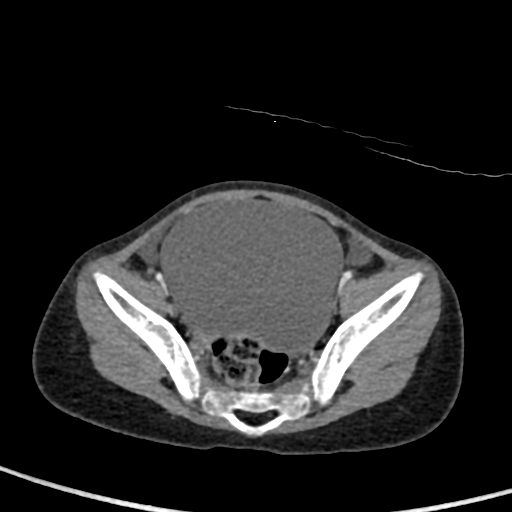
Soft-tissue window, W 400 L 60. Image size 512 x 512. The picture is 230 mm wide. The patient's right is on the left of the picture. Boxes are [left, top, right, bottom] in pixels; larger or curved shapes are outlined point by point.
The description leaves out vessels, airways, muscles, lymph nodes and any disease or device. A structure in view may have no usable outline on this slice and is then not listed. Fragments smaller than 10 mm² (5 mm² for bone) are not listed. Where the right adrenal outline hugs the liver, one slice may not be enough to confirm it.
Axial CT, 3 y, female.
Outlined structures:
| Structure | Location |
|---|---|
| Small intestine | outline 167,223 169,224 169,226 156,247 157,266 145,264 138,257 136,251 |
| Urinary bladder | outline 230,198 255,198 300,208 323,220 337,236 343,259 331,314 324,331 306,347 276,349 241,331 198,335 192,332 178,308 160,266 162,242 186,212 209,202 |
| Large intestine | [208, 333, 263, 387] |
| Rectum | [257, 347, 291, 386] |
| Bones | outline 97,274 113,280 175,329 189,350 198,374 197,393 193,397 187,398 179,391 169,371 153,350 108,305 98,287; outline 212,391 227,394 271,394 281,396 301,394 307,398 309,408 305,414 299,417 286,419 265,431 251,433 239,429 225,417 211,414 204,409 204,396 with a hole 236,409 249,411 275,409 278,415 269,422 254,427 239,420 233,412; outline 416,274 420,277 419,281 403,310 358,353 344,371 330,397 325,401 319,399 314,393 312,376 326,345 337,329 396,284 |
| Skin surface | outline 234,180 275,182 311,192 383,234 420,250 439,266 459,303 464,359 456,399 434,429 403,445 351,453 279,455 229,449 193,449 97,427 64,413 45,397 33,372 34,341 44,313 72,265 94,246 129,230 183,194 205,185 |